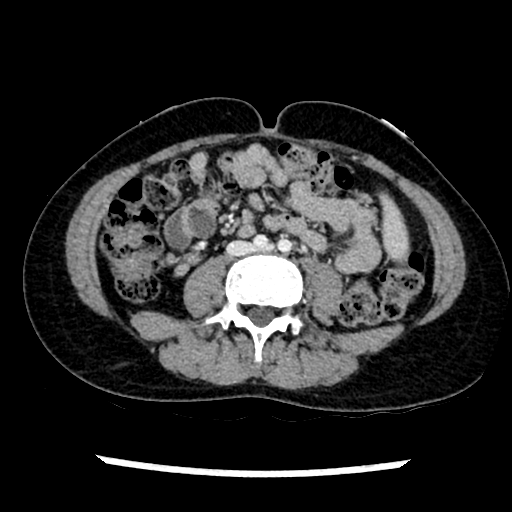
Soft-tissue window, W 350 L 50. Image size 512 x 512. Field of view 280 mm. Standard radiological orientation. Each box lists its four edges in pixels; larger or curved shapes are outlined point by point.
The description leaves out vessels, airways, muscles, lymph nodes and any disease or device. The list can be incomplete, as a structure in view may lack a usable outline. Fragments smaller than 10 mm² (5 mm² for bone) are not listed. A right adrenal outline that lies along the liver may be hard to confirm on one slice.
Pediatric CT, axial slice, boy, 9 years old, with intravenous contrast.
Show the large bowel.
Outline (114, 198) (149, 208) (159, 218) (159, 234) (164, 243) (166, 266) (161, 276) (161, 291) (151, 301) (135, 303) (118, 293) (98, 245) (103, 214); outline (281, 140) (288, 140) (314, 150) (320, 148) (331, 152) (351, 169) (356, 178) (355, 187) (344, 195) (317, 195) (304, 181) (292, 177) (283, 166) (275, 152) (276, 145); outline (415, 248) (426, 259) (425, 282) (417, 300) (396, 321) (382, 320) (375, 324) (347, 326) (337, 320) (338, 304) (349, 285) (363, 276) (374, 277) (385, 267) (400, 267) (406, 261) (409, 252).
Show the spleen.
Outline (383, 193) (389, 197) (397, 206) (401, 214) (407, 234) (408, 251) (405, 258) (401, 260) (393, 257) (387, 251) (384, 245) (384, 210) (380, 196).
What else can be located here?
Small bowel: outline (199, 149) (205, 150) (209, 156) (207, 178) (199, 185) (194, 185) (188, 178) (181, 179) (178, 182) (182, 194) (179, 206) (184, 206) (206, 189) (219, 196) (221, 207) (216, 217) (215, 233) (203, 239) (193, 239) (185, 250) (178, 251) (165, 241) (163, 235) (164, 220) (172, 209) (163, 212) (148, 205) (128, 201) (115, 192) (125, 181) (137, 174) (161, 176) (171, 159) (179, 155) (190, 157); outline (252, 142) (258, 142) (273, 152) (282, 168) (293, 179) (303, 182) (315, 196) (348, 196) (362, 205) (376, 208) (379, 219) (374, 233) (383, 250) (379, 265) (367, 273) (338, 271) (334, 260) (346, 245) (346, 236) (332, 231) (321, 221) (309, 224) (327, 238) (324, 254) (309, 248) (287, 232) (268, 231) (263, 215) (278, 214) (286, 208) (280, 199) (279, 189) (269, 182) (259, 188) (265, 210) (253, 217) (257, 231) (251, 237) (239, 238) (236, 229) (242, 217) (244, 193) (241, 189) (229, 193) (221, 190) (218, 181) (226, 173) (216, 164) (216, 159) (226, 148) (241, 149)
Bone: outline (259, 255) (283, 258) (293, 265) (299, 273) (302, 290) (299, 300) (288, 306) (238, 301) (235, 304) (237, 311) (259, 328) (285, 315) (297, 318) (301, 324) (296, 333) (290, 322) (284, 331) (273, 331) (263, 342) (261, 359) (258, 361) (253, 336) (246, 327) (237, 326) (232, 319) (225, 328) (219, 321) (206, 321) (228, 306) (226, 282) (236, 263)
Body surface (skin): outline (211, 97) (241, 100) (268, 119) (297, 102) (319, 100) (345, 104) (394, 125) (437, 167) (483, 221) (510, 274) (510, 298) (497, 338) (485, 367) (474, 383) (440, 403) (381, 413) (319, 411) (255, 397) (189, 402) (142, 401) (112, 395) (88, 385) (49, 353) (32, 326) (23, 291) (26, 248) (45, 205) (84, 162) (121, 133) (166, 108)